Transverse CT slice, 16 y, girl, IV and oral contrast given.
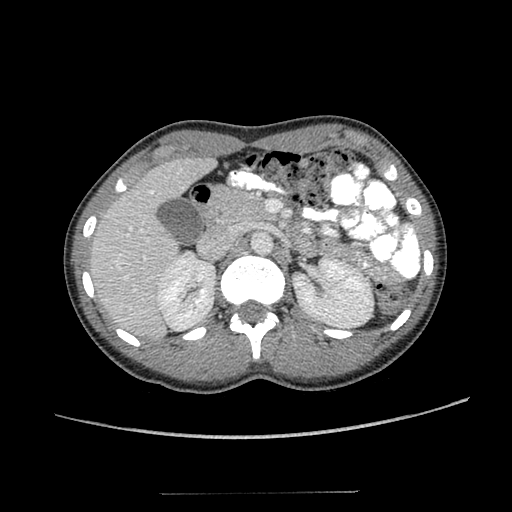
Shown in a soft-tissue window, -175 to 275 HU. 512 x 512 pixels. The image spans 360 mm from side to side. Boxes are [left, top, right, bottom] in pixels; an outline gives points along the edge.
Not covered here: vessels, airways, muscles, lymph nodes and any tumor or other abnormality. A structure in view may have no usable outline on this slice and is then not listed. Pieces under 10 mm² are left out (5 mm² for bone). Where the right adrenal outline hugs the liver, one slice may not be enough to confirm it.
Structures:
- Liver: outline 196,157 215,158 217,163 178,192 161,200 152,212 177,245 174,257 164,266 155,284 155,300 165,331 160,337 153,338 135,335 113,321 96,291 91,260 98,225 114,202 133,189 154,167 171,160
- Gallbladder: outline 173,197 179,197 189,201 201,213 204,224 203,231 201,236 193,243 185,245 178,243 159,222 155,215 155,211 159,204 164,200
- Right kidney: outline 188,250 192,250 198,258 214,266 215,295 213,306 203,320 183,331 175,331 164,319 158,305 156,289 165,268 176,257
- Duodenum: outline 198,184 209,184 216,187 220,191 220,195 217,200 211,207 206,210 197,207 190,198 190,190
- Pancreas: outline 234,191 244,192 259,198 263,202 264,208 269,214 268,216 261,219 253,220 238,220 226,216 219,209 217,203 223,194
- Small intestine: outline 240,167 244,168 250,173 257,174 264,181 273,182 279,185 287,195 283,195 276,191 262,191 258,189 247,190 228,185 224,181 227,173 231,170; outline 356,162 367,164 370,177 387,185 397,200 392,210 402,222 410,222 415,228 420,270 411,279 400,282 377,280 338,255 305,256 294,248 288,237 287,227 298,221 306,224 317,238 352,243 341,225 309,219 301,209 308,207 324,211 331,208 331,179
- Spinal canal: outline 249,300 255,300 259,302 263,307 263,315 258,320 249,321 245,319 242,314 242,306 246,301
- Large intestine: outline 335,147 350,149 356,155 356,160 329,179 327,186 329,204 323,209 299,204 278,182 264,179 242,162 246,155 266,150 314,154; outline 374,282 392,285 410,283 412,286 412,290 408,302 398,311 390,315 382,315 377,309 378,299 373,285
- Left kidney: outline 323,256 341,259 358,268 367,278 374,294 375,306 372,316 362,325 334,327 314,319 298,304 292,283 293,274 302,272 315,278 318,274 318,263
- Bones: outline 84,272 87,272 89,274 92,281 94,287 93,296 88,295 84,289 82,282 82,276; outline 91,216 95,217 96,224 93,232 88,237 83,234 83,227 86,221; [116, 179, 126, 191]; outline 118,329 121,329 135,337 140,343 139,345 134,346 123,340 117,334 116,331; outline 197,327 203,327 205,329 205,333 202,337 196,340 184,339 183,337 188,332; outline 247,255 268,259 283,274 285,283 282,295 276,301 266,305 250,298 235,304 228,301 222,293 220,288 222,275 231,263; outline 268,312 274,314 278,320 276,324 271,329 268,330 262,337 260,342 259,356 255,358 252,354 251,344 247,336 244,333 235,332 230,328 229,326 231,323 231,318 234,314 237,314 238,319 243,324 247,323 253,328 258,323 263,322; outline 326,329 345,330 350,332 351,334 346,338 335,338 325,333 324,331; [384, 165, 396, 180]; outline 406,309 410,311 408,318 396,329 391,329 390,326; outline 409,198 413,198 419,203 421,211 418,215 411,214 407,210 406,202; outline 426,250 431,254 433,259 433,267 428,275 426,274 423,268 424,252
- Skin surface: outline 322,115 358,120 384,136 419,176 439,210 447,249 445,276 437,304 419,336 378,373 330,391 300,391 257,379 219,393 187,393 143,381 123,370 89,336 76,314 66,286 66,233 87,192 136,142 175,122 209,120 261,126